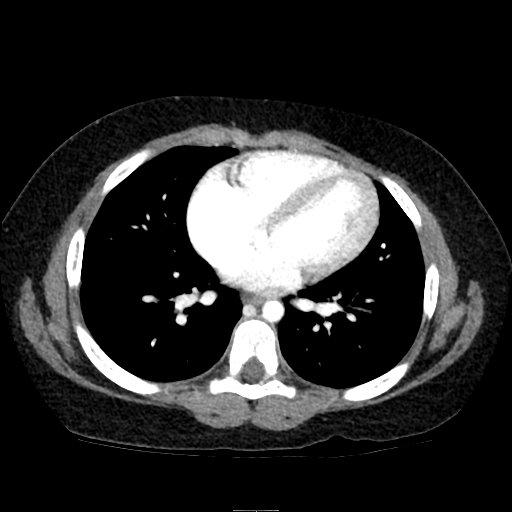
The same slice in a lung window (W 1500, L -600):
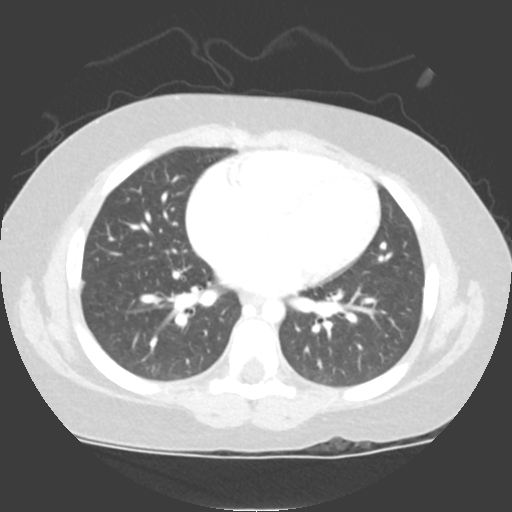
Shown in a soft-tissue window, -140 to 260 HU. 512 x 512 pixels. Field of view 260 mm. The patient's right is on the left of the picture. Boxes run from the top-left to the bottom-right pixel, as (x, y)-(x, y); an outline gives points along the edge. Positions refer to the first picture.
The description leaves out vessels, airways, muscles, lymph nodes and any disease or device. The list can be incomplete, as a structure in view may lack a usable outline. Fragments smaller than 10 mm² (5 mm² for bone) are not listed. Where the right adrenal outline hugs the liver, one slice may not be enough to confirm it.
Pediatric CT, axial slice, male, 4 years old, IV contrast given.
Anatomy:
Spinal canal: (242, 360)-(262, 381). Right lung: outline (182, 146) (230, 148) (233, 153) (216, 161) (198, 177) (185, 206) (187, 239) (192, 250) (213, 271) (215, 283) (209, 281) (205, 289) (193, 285) (188, 291) (173, 293) (166, 299) (173, 307) (169, 317) (183, 328) (190, 316) (186, 309) (193, 309) (197, 304) (211, 306) (221, 293) (218, 287) (232, 290) (237, 295) (241, 313) (231, 328) (223, 352) (204, 371) (182, 379) (162, 381) (147, 379) (125, 369) (96, 340) (82, 312) (82, 262) (88, 233) (106, 197) (141, 166) with a hole (142, 222) (148, 226) (148, 232) (133, 230) (129, 226) with a hole (144, 293) (153, 293) (162, 299) (157, 305) (145, 304) (139, 299); 60.6 cm². Left lung: outline (379, 185) (409, 219) (417, 237) (423, 263) (419, 325) (407, 350) (386, 371) (354, 385) (334, 387) (317, 383) (303, 377) (287, 361) (280, 347) (278, 329) (287, 307) (316, 314) (321, 321) (316, 321) (311, 330) (316, 334) (324, 328) (328, 337) (334, 325) (330, 319) (339, 312) (353, 324) (358, 320) (353, 310) (374, 317) (372, 307) (353, 303) (360, 294) (359, 289) (346, 303) (341, 302) (344, 293) (340, 289) (319, 301) (300, 293) (330, 280) (364, 251) (380, 225); 38.0 cm². Heart: outline (263, 150) (312, 154) (349, 166) (368, 178) (377, 199) (375, 227) (359, 252) (317, 281) (290, 291) (259, 292) (232, 283) (198, 252) (188, 231) (190, 198) (204, 174) (230, 158); 54.8 cm². Esophagus: (241, 293)-(264, 305). Bones at outline (78, 230) (82, 231) (84, 238) (81, 268) (78, 283) (76, 285) (71, 286) (68, 281) (66, 273) (66, 260) (69, 244) (74, 234); outline (78, 326) (90, 336) (99, 348) (114, 363) (137, 378) (149, 384) (155, 385) (158, 390) (153, 393) (139, 393) (122, 387) (107, 377) (94, 365) (82, 347) (77, 332); outline (145, 151) (147, 152) (146, 157) (129, 174) (105, 192) (103, 190) (109, 175) (119, 165) (136, 154); outline (251, 319) (259, 320) (274, 333) (277, 357) (276, 371) (274, 374) (268, 375) (264, 365) (255, 355) (252, 355) (242, 364) (233, 377) (241, 384) (250, 385) (265, 384) (275, 379) (294, 389) (295, 393) (292, 397) (269, 394) (251, 399) (230, 391) (211, 392) (211, 382) (222, 380) (231, 374) (230, 352) (235, 331) (241, 323); outline (403, 364) (406, 364) (407, 366) (402, 376) (385, 391) (373, 397) (362, 400) (350, 400) (344, 396) (348, 390) (369, 382) (387, 373) (397, 366); outline (383, 178) (388, 178) (396, 183) (407, 194) (420, 215) (420, 225) (417, 226) (407, 215) (385, 185) (382, 179); outline (432, 265) (434, 265) (438, 272) (438, 292) (433, 313) (429, 317) (424, 310) (424, 288) (427, 271). The skin surface is at outline (173, 95) (287, 99) (357, 112) (410, 132) (454, 166) (510, 246) (511, 272) (510, 300) (489, 358) (469, 395) (449, 419) (425, 433) (392, 441) (333, 439) (286, 451) (179, 451) (93, 440) (74, 432) (59, 418) (22, 358) (1, 300) (1, 218) (44, 160) (74, 133) (125, 106).